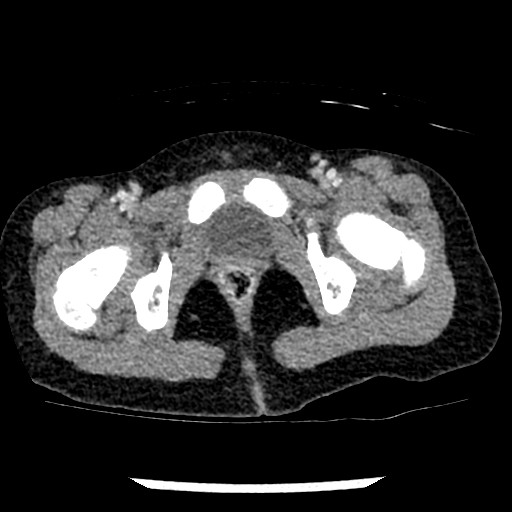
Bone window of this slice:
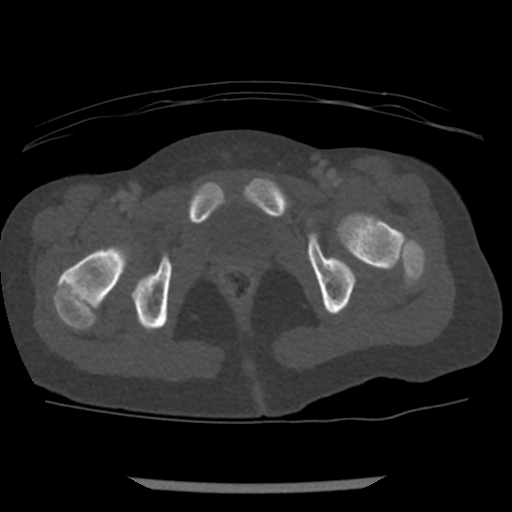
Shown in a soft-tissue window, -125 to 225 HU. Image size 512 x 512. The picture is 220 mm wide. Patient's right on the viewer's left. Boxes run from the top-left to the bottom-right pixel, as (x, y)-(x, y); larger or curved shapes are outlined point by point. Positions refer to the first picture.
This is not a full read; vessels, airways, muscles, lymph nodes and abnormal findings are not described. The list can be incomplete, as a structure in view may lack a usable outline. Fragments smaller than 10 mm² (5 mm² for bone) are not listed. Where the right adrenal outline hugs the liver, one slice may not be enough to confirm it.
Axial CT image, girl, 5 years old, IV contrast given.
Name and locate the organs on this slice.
Bladder: outline (229, 202) (251, 204) (265, 216) (272, 233) (271, 250) (267, 255) (216, 257) (212, 254) (209, 243) (210, 218) (214, 211)
Rectum: (218, 262)-(256, 304)
Upper right femur: outline (109, 245) (122, 246) (129, 252) (124, 271) (115, 287) (98, 307) (94, 325) (86, 330) (71, 327) (59, 317) (55, 308) (54, 289) (58, 278) (66, 268) (90, 252)
Upper left femur: outline (350, 212) (374, 214) (413, 238) (423, 247) (425, 266) (416, 285) (409, 288) (405, 286) (402, 277) (404, 265) (401, 258) (392, 269) (380, 269) (360, 261) (340, 243) (336, 228) (341, 218)
Remaining bones: (131, 253)-(172, 330); (188, 182)-(224, 223); (243, 178)-(288, 217); outline (313, 232) (317, 235) (317, 242) (323, 255) (327, 258) (332, 256) (341, 260) (355, 275) (356, 281) (348, 304) (336, 314) (331, 314) (325, 309) (314, 271) (307, 257) (308, 234)
Body surface (skin): outline (232, 130) (274, 134) (319, 148) (363, 148) (400, 154) (419, 160) (441, 174) (456, 191) (468, 213) (499, 295) (499, 328) (489, 351) (468, 366) (436, 377) (424, 380) (373, 379) (324, 397) (293, 413) (269, 417) (190, 417) (131, 411) (81, 403) (41, 385) (22, 358) (1, 303) (4, 299) (0, 271) (1, 224) (24, 198) (48, 183) (71, 176) (123, 170) (186, 138)